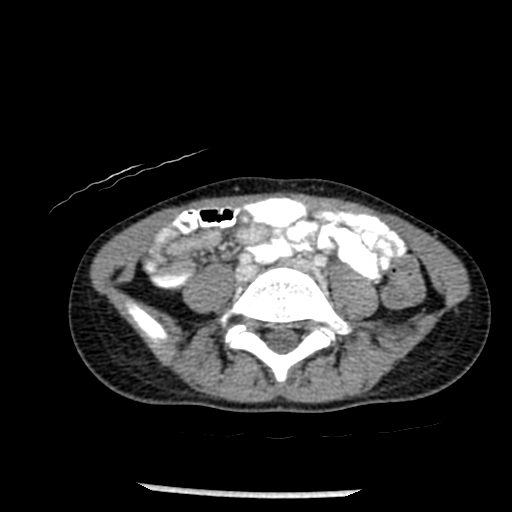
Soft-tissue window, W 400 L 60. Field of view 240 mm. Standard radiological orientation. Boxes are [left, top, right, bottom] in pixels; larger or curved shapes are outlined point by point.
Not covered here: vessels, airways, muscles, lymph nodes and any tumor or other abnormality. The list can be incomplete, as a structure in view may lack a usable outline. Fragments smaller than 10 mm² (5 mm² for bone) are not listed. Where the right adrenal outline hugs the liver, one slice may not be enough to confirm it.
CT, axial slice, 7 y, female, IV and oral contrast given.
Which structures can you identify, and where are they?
Small bowel at outline 273,198 287,198 309,208 377,216 394,229 407,246 391,261 383,277 374,282 327,251 301,251 270,263 258,264 252,254 234,239 230,229 217,247 193,254 198,268 186,282 173,289 150,283 141,256 154,234 186,209 248,204; area 29.6 cm². Large bowel at [379, 252, 427, 308]; area 4.2 cm². Bone at outline 132,305 135,305 144,311 158,323 164,331 165,337 156,338 154,340 152,337 148,335 140,327 129,312 129,308; outline 282,267 309,276 349,330 339,333 333,329 334,338 328,345 292,364 285,378 279,381 273,370 254,353 231,347 226,341 226,334 232,327 244,325 247,332 257,336 270,350 283,355 294,350 314,330 330,327 325,321 310,318 271,322 230,311 259,276. Body surface (skin): outline 249,176 315,178 346,184 409,213 459,244 479,268 490,301 487,337 469,369 455,382 427,397 321,413 244,413 192,405 148,404 123,397 99,381 75,347 68,317 72,282 88,247 111,226 162,200 220,180.